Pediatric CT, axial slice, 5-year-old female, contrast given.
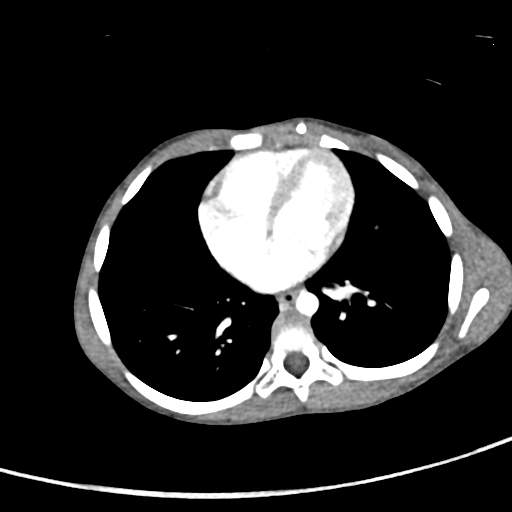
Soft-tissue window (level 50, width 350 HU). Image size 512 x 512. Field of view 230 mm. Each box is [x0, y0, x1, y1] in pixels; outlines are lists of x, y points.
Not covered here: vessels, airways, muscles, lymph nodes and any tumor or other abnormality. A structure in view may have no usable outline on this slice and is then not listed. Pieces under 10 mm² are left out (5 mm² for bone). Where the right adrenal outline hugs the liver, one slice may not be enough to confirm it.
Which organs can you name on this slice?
Vertebral canal, lungs, heart and esophagus.
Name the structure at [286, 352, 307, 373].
Vertebral canal.
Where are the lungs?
Outline 219,150 230,150 232,155 201,194 197,206 201,235 217,264 253,292 272,296 278,312 271,324 269,347 255,376 240,389 219,399 190,401 155,389 124,364 112,343 98,293 99,277 112,226 146,179 168,160 with a hole 227,316 232,323 217,338 215,329; outline 340,150 375,160 410,187 427,204 449,250 447,311 443,323 435,338 422,351 392,365 363,367 340,360 317,338 311,324 320,301 307,287 307,282 343,243 354,208 354,185 337,154 with a hole 346,280 360,290 347,300 338,302 321,291 325,285 342,285.
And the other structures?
- Heart: outline 298,148 326,152 343,165 352,190 347,223 337,248 310,274 281,289 258,291 229,272 212,252 200,224 202,200 214,178 237,159 259,151
- Esophagus: [279, 290, 296, 302]
- Bone: outline 90,290 93,290 95,292 105,318 109,333 109,343 107,344 98,335 91,318 88,300; [94, 226, 108, 270]; outline 148,167 150,171 138,190 126,202 123,203 122,199 130,184 140,173; outline 126,373 131,374 147,386 166,396 190,402 214,402 221,400 241,390 254,380 255,381 250,396 235,405 214,412 203,414 186,414 165,408 147,398 132,385 127,378; [231, 134, 261, 149]; outline 286,328 301,328 309,334 318,349 319,358 338,370 335,363 324,358 322,347 340,362 361,368 384,368 400,364 417,356 433,344 437,347 421,367 404,376 358,380 348,377 340,370 342,379 337,385 324,379 314,380 308,386 304,401 292,387 286,385 280,385 262,397 256,391 256,386 269,370 258,375 265,359 271,368 274,343 with a hole 299,348 309,358 310,364 305,373 296,379 284,369 282,361 286,349; [319, 135, 347, 149]; [378, 155, 417, 187]; [429, 197, 451, 235]; [448, 255, 462, 312]; outline 482,288 485,288 488,291 487,301 472,318 465,334 461,337 459,333 468,313 472,298 475,293
- Body surface (skin): outline 298,117 318,118 372,134 416,160 473,223 510,253 510,320 475,349 420,386 364,411 299,415 243,427 206,426 155,411 110,380 90,360 78,340 74,324 74,296 80,267 97,221 124,179 163,142 197,130 243,128